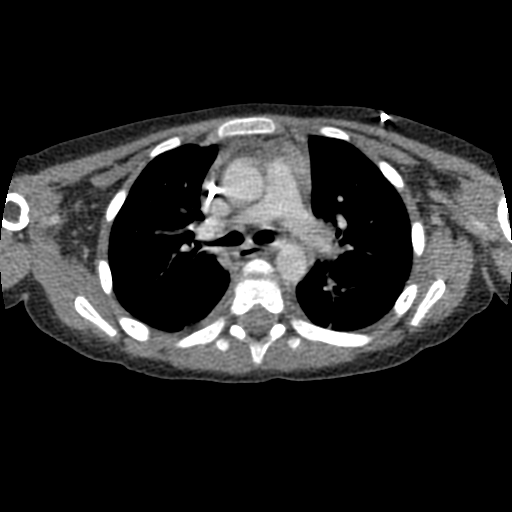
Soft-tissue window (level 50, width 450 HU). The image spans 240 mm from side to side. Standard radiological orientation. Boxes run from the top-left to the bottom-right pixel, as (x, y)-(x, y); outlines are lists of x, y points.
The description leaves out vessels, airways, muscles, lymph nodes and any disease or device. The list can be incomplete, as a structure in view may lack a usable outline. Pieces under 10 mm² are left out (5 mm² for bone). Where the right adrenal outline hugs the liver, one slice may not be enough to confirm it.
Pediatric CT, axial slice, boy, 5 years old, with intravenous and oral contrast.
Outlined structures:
[{"structure": "right lung", "location": ["outline (189, 144) (215, 149) (199, 187) (200, 217) (194, 212) (191, 220) (181, 227) (159, 228) (153, 232) (165, 236) (189, 234) (190, 238) (171, 257) (179, 252) (186, 258) (192, 254) (192, 259) (199, 254) (203, 258) (211, 257) (227, 277) (227, 285) (204, 316) (169, 330) (144, 321) (118, 298) (110, 266) (110, 236) (120, 210) (144, 169) (161, 154)"], "area": "31.0 cm²"},
{"structure": "esophagus", "location": ["(233, 243)-(265, 263)"], "area": "1.0 cm²"},
{"structure": "spinal canal", "location": ["(244, 308)-(270, 335)"]},
{"structure": "left lung", "location": ["outline (311, 136) (335, 138) (356, 147) (399, 194) (409, 218) (412, 263) (408, 278) (391, 308) (378, 320) (358, 329) (336, 330) (314, 323) (296, 297) (297, 285) (316, 263) (329, 262) (342, 252) (336, 232) (346, 226) (341, 215) (323, 219) (312, 210) (308, 148)"], "area": "33.4 cm²"},
{"structure": "bones", "location": ["(2, 193)-(29, 230)", "outline (78, 296) (82, 296) (99, 316) (115, 331) (114, 335) (111, 336) (95, 323) (81, 315) (76, 310) (74, 302)", "(98, 261)-(111, 293)", "(106, 191)-(125, 220)", "(120, 318)-(148, 340)", "(151, 138)-(179, 156)", "outline (220, 320) (223, 321) (223, 325) (217, 335) (212, 340) (205, 343) (198, 343) (186, 347) (178, 345) (178, 343) (184, 338)", "(216, 340)-(227, 350)", "(218, 116)-(275, 138)", "(230, 325)-(245, 339)", "(232, 279)-(283, 314)", "(244, 259)-(271, 274)", "outline (275, 324) (281, 324) (285, 328) (283, 333) (268, 345) (259, 362) (254, 361) (251, 346) (258, 345) (261, 347) (266, 344) (271, 338) (270, 330)", "(289, 339)-(299, 348)", "outline (294, 321) (306, 322) (319, 328) (331, 330) (334, 332) (358, 334) (366, 336) (369, 339) (362, 345) (357, 346) (338, 346) (324, 341) (313, 340) (300, 334) (294, 327)", "(322, 127)-(347, 139)", "(380, 162)-(403, 187)", "(395, 285)-(416, 315)", "outline (438, 279) (442, 280) (445, 286) (443, 293) (428, 308) (417, 324) (412, 324) (411, 321) (418, 307) (426, 296) (430, 287)", "(412, 222)-(424, 254)", "(497, 198)-(510, 240)"]},
{"structure": "skin surface", "location": ["outline (242, 103) (367, 107) (420, 122) (480, 148) (491, 160) (510, 205) (510, 294) (487, 306) (447, 339) (395, 366) (329, 379) (251, 383) (154, 377) (87, 357) (47, 334) (22, 309) (1, 297) (1, 207) (14, 174) (25, 158) (60, 142) (123, 124)"]}]